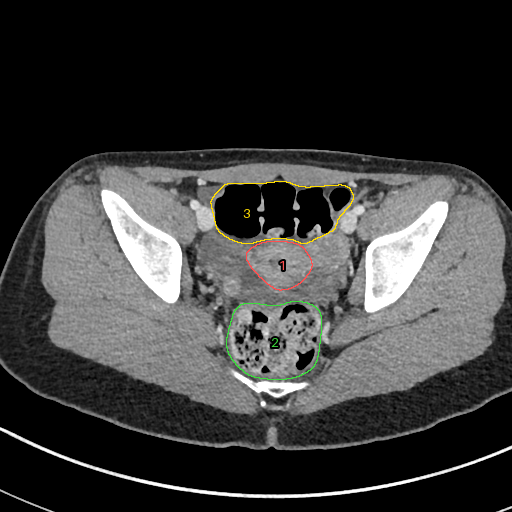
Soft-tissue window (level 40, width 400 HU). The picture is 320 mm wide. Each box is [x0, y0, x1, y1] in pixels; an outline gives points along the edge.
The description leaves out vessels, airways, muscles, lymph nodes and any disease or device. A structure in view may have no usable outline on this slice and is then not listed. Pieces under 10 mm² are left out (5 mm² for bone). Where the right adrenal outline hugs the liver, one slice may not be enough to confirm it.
Axial CT, 12 y, girl, with contrast.
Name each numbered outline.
1: uterus with cervix
2: rectum
3: large bowel
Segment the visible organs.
- Large bowel: outline 274,181 306,187 341,184 350,188 353,199 332,231 307,243 285,238 241,243 218,231 210,201 224,184
- Rectum: outline 290,301 307,302 320,312 320,343 314,366 299,376 286,379 248,375 231,359 226,347 234,310 243,303 279,305
- Uterus with cervix: [246, 241, 312, 290]
- Gonads: [200, 234, 228, 261]; [311, 234, 348, 267]
- Bone: outline 103,190 116,193 145,222 171,236 179,245 182,263 179,294 175,301 167,302 161,298 133,268 104,208 101,195; outline 235,372 250,380 253,385 263,381 278,383 289,382 293,384 304,383 305,385 299,389 295,389 293,391 278,396 272,395 267,391 257,393 247,384 237,378 234,375; outline 437,201 447,204 447,213 417,273 396,300 368,312 364,307 365,253 368,246 380,236 406,228
- Body surface (skin): outline 209,148 335,150 445,162 462,166 479,176 511,209 510,394 416,435 351,449 302,452 241,447 203,449 147,437 44,399 1,369 1,264 29,212 56,179 74,163 93,154